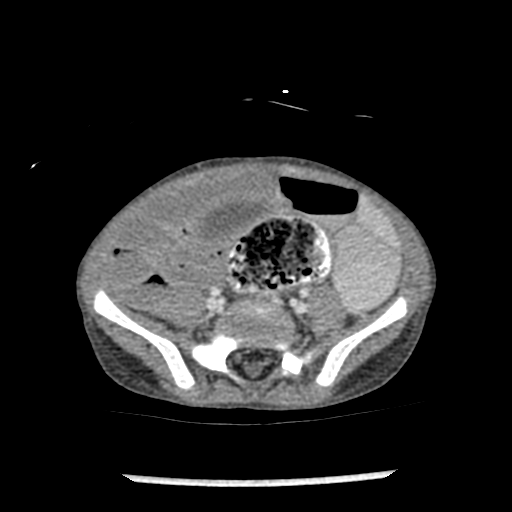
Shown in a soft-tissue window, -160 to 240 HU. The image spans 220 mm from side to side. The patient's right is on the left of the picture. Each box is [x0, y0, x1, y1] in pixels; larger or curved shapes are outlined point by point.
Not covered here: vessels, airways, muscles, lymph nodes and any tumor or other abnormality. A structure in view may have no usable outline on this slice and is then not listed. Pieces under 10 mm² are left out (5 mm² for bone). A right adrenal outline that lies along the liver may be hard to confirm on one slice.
Axial CT, male, 2 years old, with intravenous and oral contrast.
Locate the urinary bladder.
Outline 243,195 265,196 273,200 277,208 275,211 267,212 239,233 221,243 209,244 199,239 194,230 194,223 198,214 215,202.
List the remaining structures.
Small intestine: outline 254,171 304,174 346,184 361,192 390,222 401,246 401,278 390,298 371,313 350,314 331,280 336,264 335,251 325,229 305,214 279,211 280,204 274,197 257,191 212,201 193,218 192,231 200,242 216,246 230,241 222,260 225,286 204,288 195,284 184,285 177,290 163,314 130,308 114,296 107,277 108,253 116,236 141,208 172,190 200,180
Large intestine: outline 274,213 297,214 322,229 331,249 331,271 320,283 290,291 261,295 235,293 224,273 226,255 243,232
Bones: outline 100,291 102,291 111,302 133,322 149,332 168,340 175,346 193,380 193,383 189,387 183,388 176,383 164,356 148,339 141,334 109,319 95,309 95,297; outline 221,335 227,338 231,338 236,342 235,348 232,349 225,357 225,365 226,368 238,378 238,380 232,379 223,371 210,369 201,364 193,356 192,351 196,346 210,345 218,336; [276, 344, 286, 349]; [282, 352, 311, 373]; outline 399,298 402,298 405,301 406,312 401,317 373,331 359,341 344,358 333,380 328,385 319,384 316,380 324,367 330,351 342,340 373,323
Skin surface: outline 226,156 281,156 320,164 380,194 415,225 433,261 435,289 411,354 380,387 350,401 309,411 198,409 131,391 102,368 86,334 76,293 76,278 84,253 102,227 140,192 185,166